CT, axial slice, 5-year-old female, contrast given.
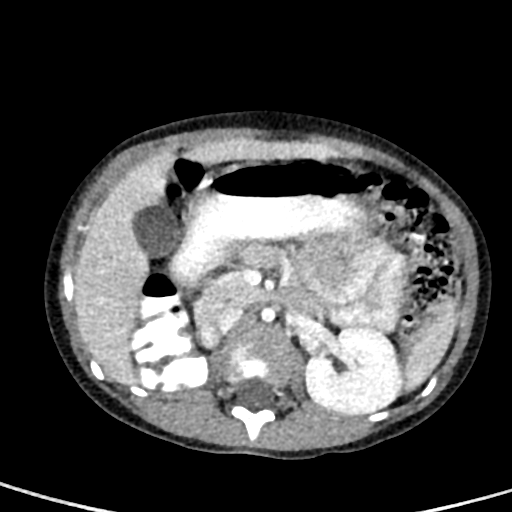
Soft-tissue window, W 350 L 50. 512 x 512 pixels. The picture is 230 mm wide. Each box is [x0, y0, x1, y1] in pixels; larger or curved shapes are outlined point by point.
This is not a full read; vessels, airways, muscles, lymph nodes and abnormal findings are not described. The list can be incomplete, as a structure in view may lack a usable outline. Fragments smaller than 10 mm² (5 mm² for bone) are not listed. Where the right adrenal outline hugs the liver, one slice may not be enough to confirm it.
Outlined structures:
| Organ or tissue | Where |
|---|---|
| Liver | outline 164,151 173,152 175,156 165,172 161,196 135,203 127,210 131,237 147,267 137,288 137,307 128,339 134,380 123,384 105,372 82,336 76,307 77,266 90,226 114,187 142,161; outline 225,139 310,142 330,146 335,148 338,153 336,156 327,159 313,157 289,159 236,158 208,164 186,152 198,145 |
| Gallbladder | outline 147,202 160,202 164,204 173,214 179,229 179,236 172,249 158,257 148,257 141,251 135,241 130,225 130,210 134,206 |
| Spleen | outline 450,317 455,318 455,325 449,344 442,357 420,385 411,391 405,391 405,372 410,350 434,326 |
| Stomach | outline 252,161 309,162 346,174 363,196 366,207 364,226 358,230 316,230 287,239 252,241 196,285 189,288 180,286 168,268 168,261 182,241 182,212 186,203 211,169 |
| Pancreas | outline 232,272 238,272 243,274 251,284 250,293 245,299 237,302 225,303 212,299 204,293 205,289 211,283 225,274 |
| Duodenum | outline 202,296 218,304 223,305 223,308 217,317 219,336 216,344 211,348 204,346 195,335 195,319 192,304 195,300 |
| Small intestine | outline 365,228 407,259 403,298 395,326 388,332 363,324 341,328 327,317 295,306 288,295 293,265 287,258 277,266 249,265 241,259 241,251 255,242 296,250 300,245 298,238 303,235 315,232 352,233 |
| Large intestine | outline 160,268 167,270 180,288 193,338 207,359 207,380 198,388 164,392 145,388 136,381 131,335 139,307 138,291 146,275; outline 185,154 203,162 206,165 206,170 188,197 178,201 169,201 164,196 166,174 174,161; outline 337,159 377,164 406,177 445,209 459,233 464,256 461,309 432,325 404,356 399,354 389,336 399,322 408,284 409,258 368,227 368,205 359,184 350,174 325,163 |
| Left kidney | outline 349,327 373,328 386,336 395,349 401,369 403,385 400,393 384,407 369,413 345,414 334,411 314,401 306,388 306,367 313,356 319,360 324,373 329,377 355,371 360,367 360,362 338,339 338,335 |
| Bones | [64, 275, 73, 299]; [91, 362, 103, 378]; [132, 386, 145, 395]; outline 237,406 243,407 254,414 262,410 269,410 273,413 273,419 264,422 260,427 257,435 253,439 251,439 244,422 232,413 232,410; [235, 350, 266, 377]; [370, 412, 386, 420]; [423, 379, 435, 395] |
| Skin surface | outline 257,109 322,116 360,127 397,144 432,168 459,194 477,220 487,244 491,265 489,312 481,345 467,375 448,400 425,420 364,449 308,459 275,459 197,451 158,439 123,423 98,406 69,372 50,332 44,303 48,249 68,198 87,172 113,147 150,128 203,114 |